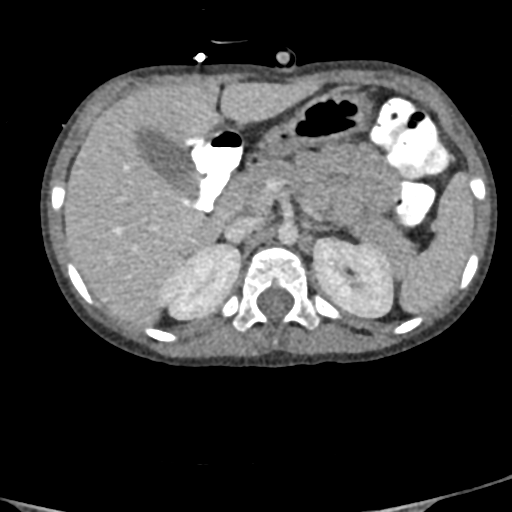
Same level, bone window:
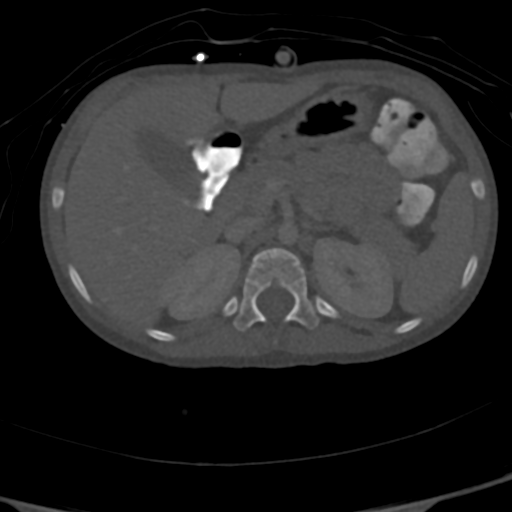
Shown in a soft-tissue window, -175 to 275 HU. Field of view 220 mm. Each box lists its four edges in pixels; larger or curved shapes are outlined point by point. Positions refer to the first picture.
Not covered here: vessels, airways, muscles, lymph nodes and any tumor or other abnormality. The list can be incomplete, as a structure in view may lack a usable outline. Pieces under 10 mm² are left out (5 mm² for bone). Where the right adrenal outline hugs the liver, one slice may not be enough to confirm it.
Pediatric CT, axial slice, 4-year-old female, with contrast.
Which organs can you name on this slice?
Liver, gallbladder, right kidney, large intestine, duodenum, pancreas, spinal canal, stomach, small intestine, left kidney and spleen.
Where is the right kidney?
Outline (211, 244) (233, 246) (240, 254) (241, 266) (231, 290) (215, 309) (203, 316) (187, 320) (170, 316) (158, 301) (165, 277) (183, 258).
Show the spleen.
Outline (459, 172) (468, 175) (474, 220) (473, 239) (465, 265) (456, 283) (442, 300) (420, 312) (408, 311) (400, 304) (402, 285) (414, 259) (436, 237) (437, 214) (442, 197) (450, 181).
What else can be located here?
Liver: outline (242, 82) (319, 87) (272, 117) (262, 120) (227, 119) (194, 137) (172, 135) (149, 124) (142, 124) (137, 129) (135, 146) (147, 165) (186, 208) (209, 215) (221, 228) (213, 243) (191, 251) (169, 268) (157, 291) (157, 303) (162, 312) (157, 322) (141, 325) (117, 317) (101, 303) (81, 276) (66, 238) (68, 183) (89, 132) (112, 103) (140, 90) (174, 84)
Gallbladder: outline (143, 126) (151, 126) (160, 130) (179, 142) (188, 151) (197, 173) (197, 197) (188, 197) (177, 191) (148, 163) (140, 151) (136, 139) (139, 130)
Large intestine: outline (224, 128) (233, 128) (243, 136) (244, 145) (241, 159) (229, 172) (224, 187) (211, 202) (212, 211) (208, 213) (204, 210) (193, 209) (187, 206) (178, 195) (196, 200) (201, 194) (198, 170) (191, 152) (182, 141) (197, 139); outline (395, 97) (413, 103) (432, 119) (450, 155) (443, 170) (414, 180) (417, 184) (427, 184) (433, 188) (435, 199) (422, 222) (412, 228) (401, 227) (391, 216) (401, 194) (401, 177) (389, 165) (385, 153) (368, 137) (383, 103)
Duodenum: outline (251, 151) (263, 152) (266, 156) (266, 159) (254, 164) (246, 172) (246, 182) (249, 190) (258, 193) (260, 196) (257, 212) (254, 214) (241, 214) (232, 222) (223, 223) (213, 215) (215, 208) (214, 201) (228, 184) (231, 178) (231, 172) (240, 172) (244, 168) (245, 156)
Pancreas: outline (272, 159) (278, 159) (293, 165) (304, 181) (326, 189) (328, 193) (328, 200) (324, 213) (311, 198) (299, 192) (292, 180) (288, 177) (282, 175) (271, 175) (266, 178) (262, 190) (253, 191) (250, 188) (248, 182) (248, 172) (254, 166); outline (361, 216) (382, 217) (389, 220) (395, 225) (405, 239) (415, 245) (415, 254) (409, 264) (405, 277) (401, 281) (396, 281) (394, 279) (392, 263) (387, 253) (380, 246) (366, 241) (352, 232) (351, 227) (353, 223)
Spinal canal: left=256, top=287, right=294, bottom=320
Stomach: outline (334, 93) (357, 94) (369, 100) (371, 122) (367, 129) (350, 139) (325, 143) (290, 157) (271, 157) (259, 148) (258, 144) (265, 135) (290, 120) (303, 106)
Small intestine: outline (354, 140) (367, 141) (383, 154) (387, 166) (399, 178) (399, 194) (388, 215) (360, 214) (347, 229) (325, 219) (330, 200) (329, 190) (323, 185) (307, 181) (294, 160) (310, 150)
Left kidney: outline (327, 236) (353, 245) (373, 244) (386, 254) (393, 283) (393, 302) (387, 313) (376, 318) (360, 317) (344, 310) (326, 295) (315, 275) (313, 252) (316, 240)
Bones: left=52, top=187, right=64, bottom=208; left=68, top=264, right=91, bottom=302; left=146, top=328, right=174, bottom=341; outline (272, 248) (282, 248) (298, 258) (304, 270) (307, 299) (315, 309) (315, 298) (320, 297) (337, 311) (337, 317) (323, 315) (317, 310) (314, 317) (302, 304) (297, 315) (307, 324) (296, 320) (285, 321) (284, 318) (293, 307) (295, 300) (293, 295) (273, 276) (271, 283) (256, 298) (256, 305) (266, 320) (255, 321) (243, 330) (234, 325) (239, 310) (225, 315) (223, 307) (233, 296) (240, 304) (253, 257) (263, 250); left=395, top=318, right=421, bottom=333; left=461, top=255, right=477, bottom=287; left=470, top=178, right=485, bottom=198
Skin surface: outline (324, 60) (383, 60) (420, 72) (453, 101) (475, 133) (495, 184) (497, 227) (489, 266) (467, 308) (446, 329) (414, 347) (379, 359) (353, 363) (184, 367) (135, 355) (95, 333) (76, 314) (60, 289) (46, 254) (40, 223) (40, 194) (46, 164) (60, 131) (78, 105) (104, 82) (146, 66) (256, 62) (291, 70)